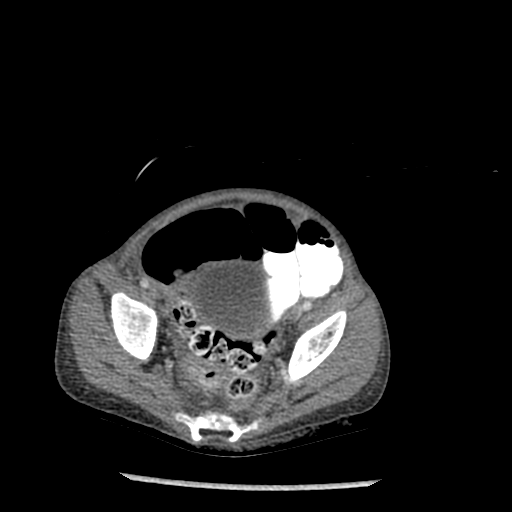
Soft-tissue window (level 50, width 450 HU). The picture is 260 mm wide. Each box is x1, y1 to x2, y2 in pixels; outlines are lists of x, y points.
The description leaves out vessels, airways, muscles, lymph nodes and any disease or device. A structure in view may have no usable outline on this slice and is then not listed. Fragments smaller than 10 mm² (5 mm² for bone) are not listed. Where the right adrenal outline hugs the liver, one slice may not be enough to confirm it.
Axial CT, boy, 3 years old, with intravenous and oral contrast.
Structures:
| Structure | Location |
|---|---|
| Large intestine | outline [247, 202, 269, 204, 299, 220, 315, 221, 326, 229, 331, 240, 330, 245, 298, 240, 287, 252, 263, 248, 256, 260, 217, 260, 204, 264, 194, 275, 189, 300, 196, 313, 210, 326, 233, 338, 246, 340, 272, 326, 280, 330, 281, 341, 271, 361, 261, 371, 252, 374, 217, 367, 181, 349, 161, 288, 144, 274, 140, 261, 142, 248, 148, 239, 174, 220, 211, 207, 239, 209]; 35.2 cm² |
| Rectum | outline [184, 356, 237, 374, 253, 376, 259, 383, 259, 392, 254, 402, 246, 411, 237, 414, 230, 409, 226, 398, 221, 394, 200, 393, 183, 388, 177, 381, 175, 368, 178, 361]; 6.8 cm² |
| Urinary bladder | outline [221, 262, 250, 266, 260, 273, 265, 282, 268, 323, 253, 335, 235, 337, 226, 334, 209, 323, 194, 305, 193, 289, 197, 277, 209, 266]; 11.8 cm² |
| Small intestine | outline [299, 243, 337, 248, 342, 261, 341, 276, 326, 293, 317, 297, 303, 295, 273, 317, 268, 287, 269, 275, 262, 262, 264, 251, 285, 255, 292, 252]; 9.9 cm² |
| Bones | outline [117, 293, 123, 293, 130, 299, 142, 303, 155, 314, 157, 321, 155, 339, 151, 351, 145, 359, 131, 354, 118, 340, 111, 315, 112, 297]; outline [178, 414, 184, 414, 190, 418, 203, 417, 208, 420, 211, 419, 211, 416, 215, 415, 215, 420, 221, 425, 221, 428, 216, 429, 210, 427, 201, 427, 198, 429, 198, 433, 201, 437, 198, 440, 195, 440, 192, 437, 192, 433, 189, 426, 181, 420, 182, 417]; x1=221 y1=416 x2=230 y2=421; x1=228 y1=421 x2=257 y2=441; outline [339, 311, 344, 311, 346, 317, 342, 334, 335, 347, 307, 374, 295, 380, 290, 380, 288, 366, 296, 342, 308, 330] |
| Skin surface | outline [232, 188, 271, 192, 297, 200, 343, 239, 381, 307, 390, 351, 385, 387, 369, 409, 344, 425, 310, 437, 242, 452, 194, 447, 88, 407, 63, 389, 54, 362, 64, 298, 73, 281, 85, 269, 173, 206, 201, 194] |